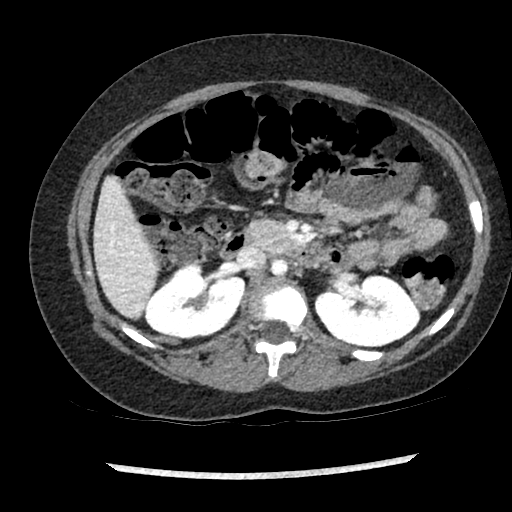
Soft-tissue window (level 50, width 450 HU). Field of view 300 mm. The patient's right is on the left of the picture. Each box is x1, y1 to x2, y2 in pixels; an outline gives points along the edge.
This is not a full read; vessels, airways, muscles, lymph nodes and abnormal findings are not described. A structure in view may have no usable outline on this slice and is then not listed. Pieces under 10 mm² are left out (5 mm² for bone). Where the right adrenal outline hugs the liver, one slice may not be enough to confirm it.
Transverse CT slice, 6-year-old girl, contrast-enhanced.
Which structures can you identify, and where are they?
Liver: outline [110, 176, 117, 180, 157, 263, 155, 279, 136, 318, 124, 315, 113, 306, 102, 287, 96, 267, 96, 215, 102, 187]
Large intestine: outline [235, 89, 269, 92, 289, 110, 289, 136, 300, 156, 286, 167, 286, 176, 281, 182, 258, 191, 247, 189, 237, 180, 232, 170, 235, 161, 232, 158, 217, 165, 215, 178, 205, 192, 204, 204, 189, 213, 186, 220, 194, 224, 211, 214, 225, 213, 232, 220, 230, 227, 204, 262, 187, 262, 163, 271, 138, 221, 138, 215, 146, 204, 124, 191, 113, 169, 118, 162, 130, 156, 132, 138, 146, 126]; x1=352 y1=107 x2=396 y2=157; x1=400 y1=252 x2=454 y2=310
Right kidney: outline [193, 263, 200, 265, 201, 276, 210, 286, 224, 277, 236, 276, 243, 279, 244, 290, 237, 308, 220, 329, 208, 335, 179, 337, 155, 329, 145, 316, 148, 300, 173, 278, 177, 269]
Duodenum: outline [244, 229, 246, 230, 247, 237, 251, 243, 247, 243, 241, 247, 232, 259, 221, 258, 219, 254, 221, 247, 232, 236]; x1=282 y1=248 x2=309 y2=261
Pancreas: x1=247 y1=217 x2=299 y2=254
Spinal canal: x1=258 y1=320 x2=291 y2=344
Small intestine: outline [306, 96, 330, 103, 355, 126, 357, 138, 351, 148, 351, 156, 355, 159, 368, 159, 377, 148, 391, 153, 404, 143, 412, 146, 422, 159, 421, 177, 437, 194, 438, 214, 450, 226, 448, 235, 428, 249, 409, 249, 393, 265, 373, 271, 340, 269, 330, 272, 318, 263, 306, 267, 304, 263, 312, 256, 311, 243, 340, 244, 370, 239, 386, 230, 379, 223, 346, 225, 326, 217, 292, 211, 285, 206, 291, 167, 302, 157, 292, 134, 292, 104]
Left kidney: outline [344, 271, 356, 274, 356, 283, 360, 285, 371, 275, 385, 276, 396, 282, 419, 314, 413, 328, 393, 341, 376, 346, 348, 343, 332, 335, 316, 311, 315, 300, 324, 292, 338, 294, 332, 280] with a hole [356, 291, 362, 291, 377, 300, 382, 307, 355, 309, 343, 296]
Bones: outline [124, 325, 127, 328, 132, 329, 143, 336, 151, 342, 154, 345, 154, 347, 144, 345, 133, 339, 123, 330, 122, 327]; outline [260, 341, 265, 341, 274, 345, 281, 344, 285, 341, 292, 341, 295, 344, 295, 351, 291, 353, 285, 352, 281, 355, 278, 362, 276, 373, 277, 374, 273, 377, 268, 374, 269, 360, 267, 354, 265, 352, 258, 352, 255, 349, 255, 345]; x1=262 y1=286 x2=306 y2=331; x1=353 y1=350 x2=382 y2=361; x1=429 y1=308 x2=453 y2=333; x1=469 y1=201 x2=482 y2=232
Skin surface: outline [266, 33, 321, 36, 377, 48, 418, 67, 456, 99, 487, 148, 510, 214, 510, 288, 489, 329, 471, 354, 444, 380, 411, 399, 334, 415, 272, 410, 226, 421, 171, 422, 130, 412, 104, 397, 78, 374, 55, 343, 40, 312, 29, 263, 30, 228, 40, 186, 55, 155, 83, 114, 128, 71, 158, 54, 199, 40]